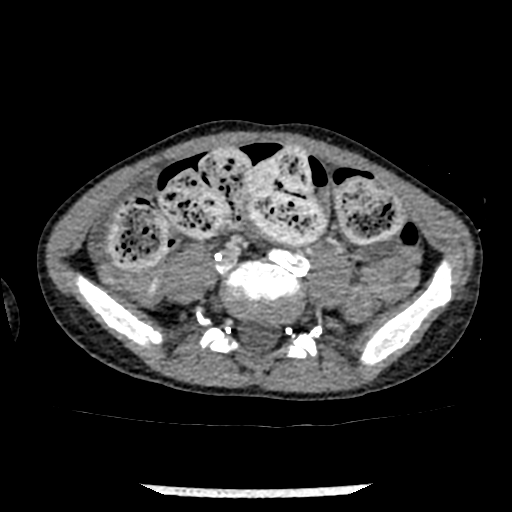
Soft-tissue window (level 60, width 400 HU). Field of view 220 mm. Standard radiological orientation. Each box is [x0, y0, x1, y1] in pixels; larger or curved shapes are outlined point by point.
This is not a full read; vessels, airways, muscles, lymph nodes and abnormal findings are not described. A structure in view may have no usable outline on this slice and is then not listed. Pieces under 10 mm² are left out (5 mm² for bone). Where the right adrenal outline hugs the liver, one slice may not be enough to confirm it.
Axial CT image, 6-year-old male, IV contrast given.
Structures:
| Structure | Location |
|---|---|
| Small intestine | outline 152,168 157,169 152,178 152,192 149,194 131,193 126,195 118,203 111,215 105,233 105,249 107,259 110,264 107,265 95,262 88,253 87,241 92,224 98,212 120,188 136,176; outline 385,242 394,242 405,248 421,246 422,260 417,283 406,297 390,303 378,303 372,289 361,278 362,262 356,252 363,247; about 8.9 cm² on this slice |
| Large intestine | outline 257,141 288,142 304,148 329,166 342,164 375,174 400,199 417,227 417,243 412,246 394,240 368,245 354,243 343,234 332,209 324,232 299,247 277,245 252,226 204,239 184,236 160,260 147,267 160,268 163,272 161,298 154,307 144,305 102,282 97,271 99,267 125,269 110,260 107,233 115,211 126,198 153,195 158,170 177,158 200,150; [343, 282, 375, 321]; about 49.6 cm² on this slice |
| Skeleton | outline 80,276 105,292 138,320 158,332 161,336 161,340 158,343 149,340 142,345 113,327 110,327 80,292 77,284; outline 210,328 218,328 227,338 229,345 232,342 235,342 237,346 226,352 213,350 210,348 209,344 205,347 202,347 200,341 204,334; [227, 261, 299, 299]; [288, 334, 316, 358]; outline 443,262 446,262 450,268 450,298 443,305 431,309 412,332 408,341 400,348 373,364 365,363 361,358 367,343 381,327 410,306 428,288 |
| Outer skin contour | outline 217,120 309,124 331,130 404,170 450,200 469,217 481,244 477,299 465,330 434,365 385,389 345,399 290,401 207,395 160,385 113,369 87,353 64,332 46,303 36,262 40,238 52,215 81,186 121,160 173,134 |